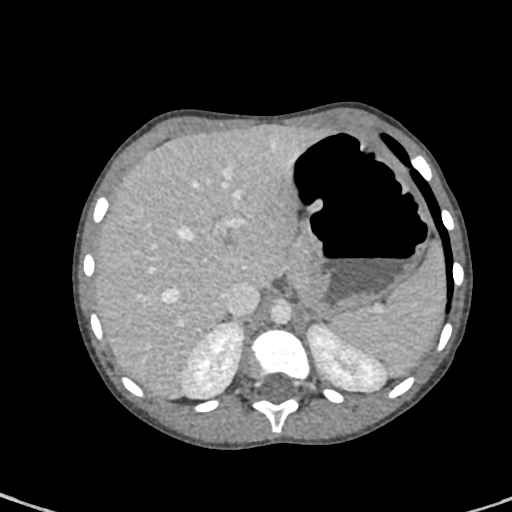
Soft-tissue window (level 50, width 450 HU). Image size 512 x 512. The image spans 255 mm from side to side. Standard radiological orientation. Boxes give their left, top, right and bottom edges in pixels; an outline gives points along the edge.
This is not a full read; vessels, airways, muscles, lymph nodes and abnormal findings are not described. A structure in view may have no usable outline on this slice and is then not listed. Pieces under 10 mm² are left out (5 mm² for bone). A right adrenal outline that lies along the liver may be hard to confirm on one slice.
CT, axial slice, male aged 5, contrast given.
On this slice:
| Label | Position |
|---|---|
| Liver | outline (260, 125) (329, 130) (307, 143) (290, 164) (296, 231) (283, 268) (264, 287) (239, 281) (222, 290) (220, 299) (227, 315) (199, 336) (183, 358) (176, 375) (181, 396) (175, 399) (160, 397) (142, 386) (122, 367) (100, 320) (96, 286) (98, 244) (104, 220) (127, 174) (160, 147) (192, 134) |
| Right kidney | outline (223, 322) (239, 324) (243, 329) (243, 343) (237, 369) (226, 387) (218, 394) (209, 398) (189, 397) (182, 391) (179, 384) (182, 367) (195, 344) |
| Vertebral canal | left=261, top=374, right=293, bottom=403 |
| Pancreas | outline (299, 235) (303, 239) (307, 257) (309, 280) (313, 297) (313, 305) (310, 307) (305, 305) (297, 295) (290, 282) (287, 272) (287, 257) (295, 239) |
| Stomach | outline (336, 131) (358, 135) (396, 169) (423, 206) (431, 233) (417, 267) (383, 299) (326, 315) (314, 298) (310, 261) (298, 222) (292, 168) (307, 146) |
| Left kidney | outline (317, 324) (329, 328) (347, 343) (381, 363) (387, 372) (385, 383) (372, 391) (352, 391) (341, 388) (325, 378) (318, 370) (308, 345) (308, 328) |
| Spleen | outline (434, 241) (439, 242) (443, 259) (443, 320) (427, 355) (407, 375) (390, 376) (382, 362) (347, 341) (329, 324) (343, 312) (383, 302) (418, 270) |
| Left lung | left=383, top=135, right=408, bottom=164; outline (413, 170) (416, 171) (427, 183) (437, 203) (437, 207) (439, 209) (439, 217) (441, 219) (443, 227) (446, 230) (447, 237) (449, 240) (449, 249) (451, 252) (451, 267) (449, 276) (446, 267) (444, 244) (442, 242) (440, 232) (432, 216) (432, 212) (428, 206) (428, 202) (412, 176) (411, 171); left=449, top=279, right=452, bottom=292 |
| Bone | left=83, top=254, right=94, bottom=275; left=90, top=314, right=102, bottom=338; left=93, top=197, right=108, bottom=222; left=122, top=377, right=142, bottom=396; left=196, top=400, right=218, bottom=411; left=252, top=330, right=308, bottom=378; outline (289, 399) (293, 399) (298, 406) (285, 417) (280, 431) (278, 432) (272, 430) (271, 422) (267, 416) (253, 406) (254, 403) (262, 400) (268, 401) (274, 405) (279, 405); left=324, top=389, right=343, bottom=402; left=389, top=377, right=413, bottom=397; left=412, top=156, right=431, bottom=180; left=438, top=324, right=451, bottom=350; left=442, top=210, right=453, bottom=229; left=453, top=263, right=463, bottom=284 |
| Body surface (skin) | outline (337, 102) (371, 106) (399, 123) (431, 154) (458, 206) (469, 250) (471, 296) (463, 335) (448, 368) (436, 384) (406, 411) (368, 433) (338, 443) (281, 443) (244, 449) (214, 449) (181, 441) (152, 427) (129, 411) (106, 386) (86, 349) (76, 317) (72, 288) (74, 244) (82, 210) (98, 176) (127, 138) (148, 121) (167, 112) (198, 109) (272, 115) |